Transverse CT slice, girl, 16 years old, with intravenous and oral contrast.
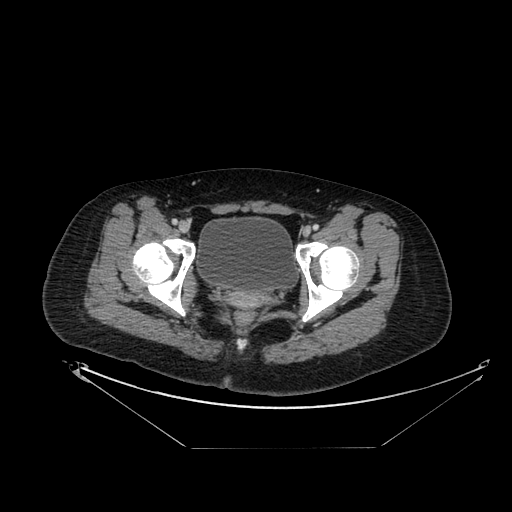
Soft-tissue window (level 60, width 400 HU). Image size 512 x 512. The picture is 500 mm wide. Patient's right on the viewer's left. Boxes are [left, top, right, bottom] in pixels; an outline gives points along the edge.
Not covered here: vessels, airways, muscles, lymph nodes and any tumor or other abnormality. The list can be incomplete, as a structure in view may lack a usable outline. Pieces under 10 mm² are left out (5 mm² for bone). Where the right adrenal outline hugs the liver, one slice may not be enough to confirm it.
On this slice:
| Organ or tissue | Where |
|---|---|
| Urinary bladder | outline 236,217 268,218 284,228 291,240 298,276 292,287 224,289 208,286 203,281 196,267 203,227 215,219 |
| Rectum | [233, 310, 256, 327] |
| Uterus and cervix | [223, 291, 278, 308] |
| Right femoral head | [133, 242, 172, 283] |
| Left femoral head | [319, 247, 358, 289] |
| Other bones | outline 176,238 192,243 195,248 193,259 185,273 179,293 184,315 177,312 152,295 147,286 149,284 156,284 162,281 172,281 177,276 184,256 180,252 174,252 163,243 166,239; outline 316,241 324,243 327,246 327,249 319,256 310,257 309,271 311,279 313,282 317,282 320,279 327,287 340,290 342,295 339,299 312,317 303,321 302,318 308,308 309,293 304,273 295,256 295,252 299,244 308,244 |
| Outer skin contour | outline 220,168 269,168 306,174 385,196 412,210 435,240 449,283 451,317 441,340 423,353 388,369 321,393 283,399 186,383 128,361 73,347 61,340 44,316 42,289 50,259 75,214 98,194 120,184 |